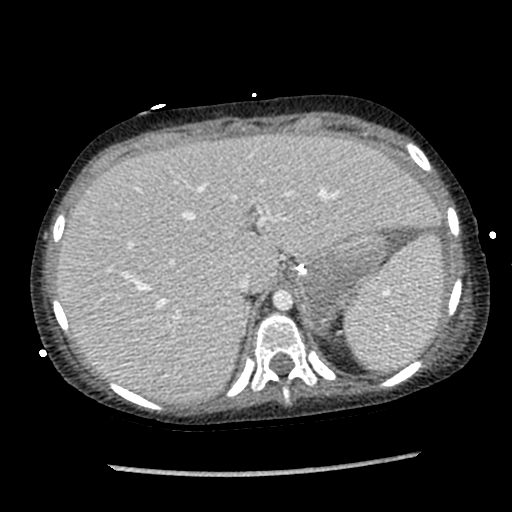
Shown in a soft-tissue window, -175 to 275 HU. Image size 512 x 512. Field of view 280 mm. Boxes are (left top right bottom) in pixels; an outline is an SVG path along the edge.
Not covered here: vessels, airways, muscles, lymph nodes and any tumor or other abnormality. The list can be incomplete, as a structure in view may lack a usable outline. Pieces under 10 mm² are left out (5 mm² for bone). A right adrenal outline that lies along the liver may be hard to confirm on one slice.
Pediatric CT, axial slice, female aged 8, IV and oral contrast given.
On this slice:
Liver at outline M260 135L319 136L371 146L390 157L423 188L439 210L442 222L431 227H377L350 235L304 256L281 252L276 281L264 289L244 295L235 361L225 386L209 401L164 403L108 379L79 346L58 289L60 248L81 198L103 172L136 156L198 142Z. Right adrenal gland at (242 302 250 336). Spinal canal: (269 353 293 374). Stomach at outline M371 233L384 238L387 248L384 259L352 287L331 325L326 330L316 329L305 311L297 287L288 274V262H304L326 250Z. Spleen: outline M424 233L437 234L441 246L443 287L437 325L423 350L403 367L385 373L372 371L358 361L346 341L343 330L346 309L364 282L400 248Z. Bones at (53 216 64 241); (53 301 67 329); outline M112 384L118 385L125 388L128 391L137 394L149 402L155 404L159 408L155 409L146 407L126 399L118 394L112 388Z; outline M247 358H249L254 363L253 368L249 374L248 382L240 392L233 396H230L228 395V392L243 371Z; outline M275 314L285 316L295 325L300 340L304 345L305 361L316 378L312 385L307 384L298 376L290 379L288 376L295 363L288 353L277 351L270 358L268 367L278 378L276 380L269 379L259 390L252 388V381L258 367L255 355L257 332L261 323Z; outline M312 351L315 352L318 359L333 372V379H326L314 369L311 362L308 359V356Z; outline M414 362H418L420 366L410 376L390 386H385L383 384L384 382Z; (407 144 429 170); (447 208 458 234); (449 281 461 313). Skin surface: outline M312 94L358 97L393 111L427 140L461 186L479 227L489 274L487 324L470 359L443 381L387 403L307 417L219 425H176L137 417L102 405L69 384L42 349L32 310L30 271L46 210L82 150L107 129L142 112Z.